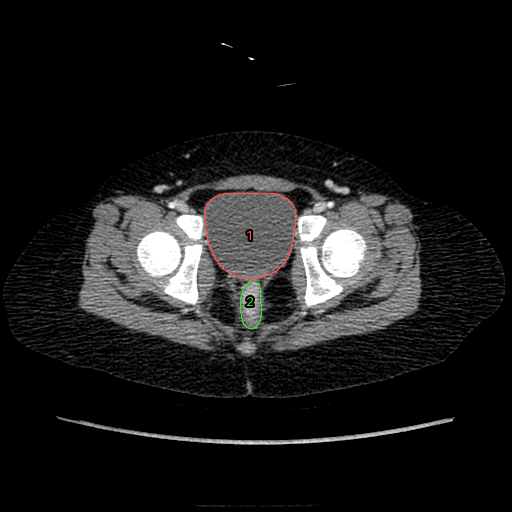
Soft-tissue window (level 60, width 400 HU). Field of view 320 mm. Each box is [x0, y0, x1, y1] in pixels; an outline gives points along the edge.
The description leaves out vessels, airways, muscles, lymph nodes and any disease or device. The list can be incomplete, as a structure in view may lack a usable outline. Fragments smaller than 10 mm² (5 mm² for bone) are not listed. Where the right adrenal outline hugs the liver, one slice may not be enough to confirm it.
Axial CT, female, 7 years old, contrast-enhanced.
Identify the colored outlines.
1: bladder
2: rectum
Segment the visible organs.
[{"structure": "bladder", "location": ["outline 223,193 275,193 292,203 296,214 292,246 287,259 276,271 258,278 244,278 229,273 215,259 208,245 204,211 212,198"], "area": "area 25.9 cm²"},
{"structure": "rectum", "location": ["[240, 282, 261, 328]"], "area": "area 3.4 cm²"},
{"structure": "head of the right femur", "location": ["[137, 232, 179, 276]"], "area": "area 5.8 cm²"},
{"structure": "head of the left femur", "location": ["[322, 229, 365, 277]"], "area": "area 6.8 cm²"},
{"structure": "remaining bones", "location": ["outline 194,244 201,245 201,252 196,272 197,299 195,303 190,303 166,293 164,291 164,287 169,284 169,279 178,272 184,259 185,247 187,245", "[176, 215, 202, 240]", "[298, 215, 326, 241]", "outline 309,246 312,246 316,249 317,261 324,273 337,284 339,284 342,288 342,290 336,295 322,302 311,305 308,305 306,303 304,297 306,294 307,280 304,262 300,251 301,248 307,248"]},
{"structure": "body surface (skin)", "location": ["outline 246,130 292,134 329,144 375,165 411,195 460,213 481,232 499,259 505,286 498,307 448,357 434,365 377,383 287,398 216,398 169,391 67,365 29,349 17,339 1,289 23,249 46,222 60,212 84,203 114,173 154,152 202,136"]}]